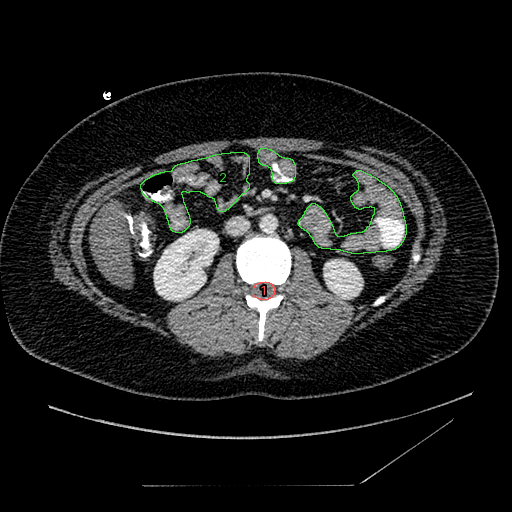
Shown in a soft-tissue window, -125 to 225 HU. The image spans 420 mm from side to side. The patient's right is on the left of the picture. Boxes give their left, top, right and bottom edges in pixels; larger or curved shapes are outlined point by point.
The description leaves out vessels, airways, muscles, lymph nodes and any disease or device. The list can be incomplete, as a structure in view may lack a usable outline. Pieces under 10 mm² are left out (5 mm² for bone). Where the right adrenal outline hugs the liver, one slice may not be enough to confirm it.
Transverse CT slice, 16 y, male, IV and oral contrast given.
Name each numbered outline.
1: vertebral canal
2: small bowel
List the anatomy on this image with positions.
- Vertebral canal: left=253, top=282, right=274, bottom=299
- Liver: outline (113, 198) (121, 203) (125, 211) (133, 272) (133, 283) (125, 288) (110, 282) (100, 271) (94, 259) (89, 237) (89, 227) (94, 214) (107, 200)
- Small bowel: outline (230, 152) (244, 152) (249, 156) (249, 174) (246, 179) (249, 188) (225, 211) (219, 211) (214, 199) (199, 191) (183, 191) (181, 193) (190, 223) (182, 232) (172, 231) (163, 208) (142, 193) (140, 184) (154, 174) (170, 171) (177, 164); left=257, top=148, right=295, bottom=183; outline (356, 170) (370, 174) (387, 185) (400, 202) (406, 234) (395, 249) (351, 253) (321, 248) (298, 225) (298, 220) (306, 208) (315, 203) (324, 210) (338, 236) (363, 231) (370, 223) (374, 208) (370, 206) (358, 209) (350, 200) (350, 196) (358, 189) (358, 183) (352, 175)
- Large bowel: left=127, top=201, right=157, bottom=261; left=372, top=255, right=397, bottom=271
- Right kidney: outline (199, 228) (213, 231) (218, 238) (215, 255) (205, 270) (207, 279) (199, 289) (185, 299) (179, 301) (166, 299) (159, 295) (154, 287) (152, 276) (156, 264) (167, 246) (187, 232)
- Left kidney: left=323, top=259, right=363, bottom=299
- Bone: left=236, top=238, right=291, bottom=283; outline (248, 296) (262, 302) (278, 296) (281, 298) (279, 304) (276, 307) (272, 307) (266, 312) (265, 322) (263, 325) (263, 336) (261, 338) (258, 336) (260, 328) (260, 314) (256, 308) (251, 307) (248, 304) (246, 300)
- Body surface (skin): outline (237, 72) (302, 74) (349, 86) (420, 121) (461, 157) (475, 177) (489, 208) (499, 253) (499, 276) (493, 304) (478, 333) (461, 350) (417, 373) (358, 393) (306, 401) (242, 395) (207, 403) (180, 403) (131, 395) (93, 383) (42, 363) (21, 347) (12, 332) (2, 296) (1, 228) (18, 191) (50, 147) (110, 99) (178, 80)